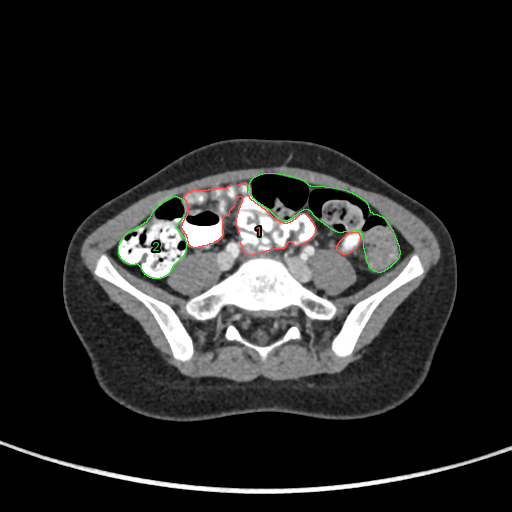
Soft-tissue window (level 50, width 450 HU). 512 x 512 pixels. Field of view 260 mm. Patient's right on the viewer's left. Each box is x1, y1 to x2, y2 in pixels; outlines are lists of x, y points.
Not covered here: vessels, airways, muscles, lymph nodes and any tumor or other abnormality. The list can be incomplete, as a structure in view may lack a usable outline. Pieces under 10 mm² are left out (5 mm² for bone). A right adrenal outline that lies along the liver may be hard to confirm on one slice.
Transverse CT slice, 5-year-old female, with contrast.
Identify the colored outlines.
1: small bowel
2: large bowel
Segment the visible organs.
- Small bowel: outline [244, 182, 247, 184, 249, 197, 277, 220, 286, 223, 305, 213, 315, 226, 314, 235, 298, 245, 289, 241, 284, 248, 247, 255, 240, 244, 236, 225, 242, 201, 239, 196, 229, 214, 222, 219, 222, 236, 207, 245, 190, 246, 181, 228, 188, 211, 184, 195, 192, 190, 225, 188]; outline [350, 232, 358, 232, 360, 235, 360, 241, 357, 247, 351, 252, 342, 254, 336, 249, 336, 246, 338, 242, 346, 234]; area 15.0 cm²
- Large bowel: outline [172, 196, 181, 198, 185, 205, 185, 214, 176, 227, 185, 238, 186, 251, 167, 275, 152, 278, 144, 274, 136, 263, 129, 264, 122, 260, 118, 254, 118, 245, 128, 231, 145, 222, 158, 205]; outline [262, 173, 293, 176, 311, 186, 339, 188, 356, 194, 367, 202, 371, 212, 385, 218, 390, 225, 399, 245, 398, 259, 384, 271, 374, 271, 366, 261, 362, 234, 358, 230, 337, 232, 307, 209, 288, 220, 279, 219, 249, 193, 250, 180]; area 24.9 cm²
- Bone: outline [103, 255, 130, 285, 170, 307, 191, 340, 193, 351, 188, 359, 181, 360, 174, 356, 170, 344, 154, 315, 141, 300, 95, 273, 98, 261]; outline [259, 259, 281, 263, 302, 287, 334, 306, 332, 316, 328, 319, 313, 318, 301, 306, 295, 304, 275, 310, 250, 310, 227, 303, 215, 315, 205, 319, 199, 319, 188, 312, 186, 306, 194, 298, 233, 275, 251, 260]; outline [229, 326, 233, 326, 240, 337, 245, 342, 258, 347, 269, 347, 279, 342, 284, 338, 288, 330, 292, 327, 297, 328, 299, 336, 296, 338, 290, 338, 275, 345, 266, 354, 265, 357, 263, 357, 255, 348, 239, 340, 228, 339, 226, 337, 226, 331]; outline [413, 256, 417, 256, 423, 271, 418, 276, 397, 287, 385, 296, 372, 311, 351, 352, 345, 356, 338, 355, 332, 349, 332, 344, 354, 307, 393, 281, 402, 272]
- Body surface (skin): outline [231, 139, 296, 140, 329, 147, 425, 206, 444, 225, 455, 253, 453, 307, 424, 380, 398, 406, 377, 415, 348, 420, 259, 412, 177, 422, 131, 411, 112, 399, 99, 384, 64, 303, 64, 263, 72, 237, 96, 209, 169, 163, 202, 146]